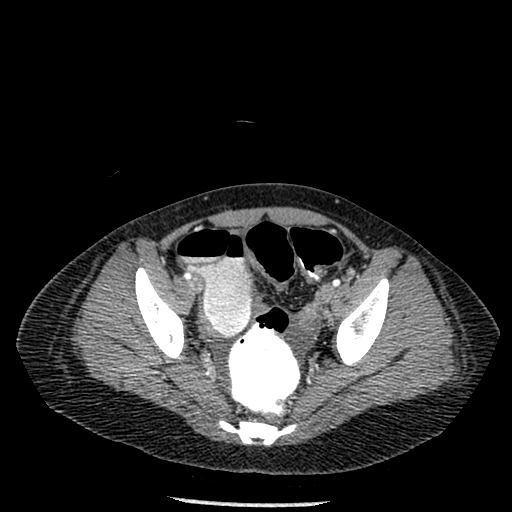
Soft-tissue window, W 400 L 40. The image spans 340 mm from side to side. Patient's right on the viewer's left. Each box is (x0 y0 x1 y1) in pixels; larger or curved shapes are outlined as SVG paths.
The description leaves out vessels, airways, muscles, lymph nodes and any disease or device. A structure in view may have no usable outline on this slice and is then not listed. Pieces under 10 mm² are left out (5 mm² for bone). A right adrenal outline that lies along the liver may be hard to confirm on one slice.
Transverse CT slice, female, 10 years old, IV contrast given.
Anatomy:
Large intestine: (175 227 230 263); outline M257 296L294 316L293 337L301 369L300 378L284 413L274 419L259 417L239 408L222 387L213 360L218 342L248 326Z; outline M263 220L332 232L341 240L344 255L336 265L325 271L317 283L309 285L297 272L285 287L276 289L250 265L243 246V232Z
Gonads (ovaries): (200 318 216 340); (296 300 320 351)
Small intestine: outline M233 233L240 238L251 284V311L248 323L240 331L231 335H223L217 332L202 314L201 297L204 277L201 271L203 266L217 262L227 254Z
Bones: outline M139 268L145 271L161 300L181 320L184 340L177 357H170L161 350L150 334L140 312L135 291V277Z; outline M222 421L229 424L237 430L240 428V422L254 421L273 426L279 431L291 425H294L295 427L292 431L278 436L273 442L269 444H265L264 440L260 437H252L250 443H245L242 441L237 432L227 431L221 427L220 422Z; outline M383 279L387 280L389 286L385 315L379 333L360 359L347 364L341 358L337 348L336 338L338 329L341 323Z
Skin surface: outline M260 182L309 186L357 204L416 240L458 274L485 305L497 327L493 349L469 396L435 436L392 459L346 473H230L163 461L106 439L63 416L44 399L20 354L18 331L29 305L46 283L95 242L139 216L217 188Z